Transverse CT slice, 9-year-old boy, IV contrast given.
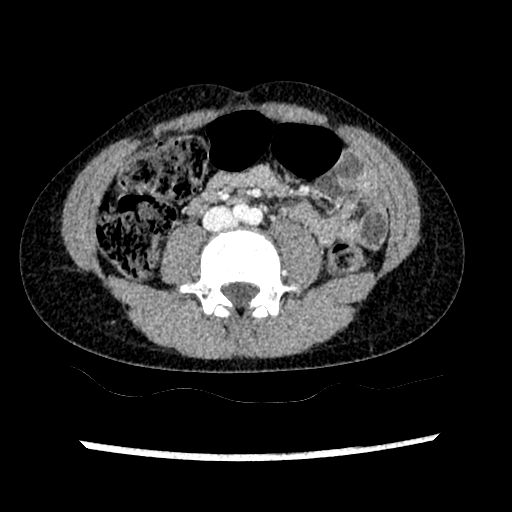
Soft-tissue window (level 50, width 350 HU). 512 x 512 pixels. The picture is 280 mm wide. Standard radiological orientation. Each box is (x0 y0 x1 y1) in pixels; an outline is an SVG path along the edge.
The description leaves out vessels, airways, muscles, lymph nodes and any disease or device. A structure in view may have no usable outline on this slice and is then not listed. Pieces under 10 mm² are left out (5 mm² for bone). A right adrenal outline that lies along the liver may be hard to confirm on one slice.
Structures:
[{"structure": "large intestine", "location": ["outline M239 109L258 110L279 122H300L329 128L341 140L342 154L328 171L310 180L291 174L269 152L243 171L228 172L209 167L198 190L181 207L177 222L163 244L154 273L144 280L127 279L103 257L94 238L98 208L105 194L117 187L120 166L133 152L157 140L185 133L203 137L204 126L209 121Z", "(325 242 369 275)"]},
{"structure": "small intestine", "location": ["outline M264 162L270 165L291 188L300 189L301 193L273 197L258 187L251 186L246 190L247 201L217 202L210 206L199 218L185 216L184 210L187 205L203 191L215 172L222 171L237 174Z", "outline M346 147L368 161L385 193L388 232L385 241L375 252L347 240L324 249L303 225L277 214L285 200H307L318 215L326 218L335 215L339 209L338 201L319 189L314 182L341 160Z"]},
{"structure": "bones", "location": ["outline M236 230L263 236L273 246L279 259L281 284L294 288L281 293L275 315L269 312L257 317L253 314L256 308L250 303L260 290L252 282L229 281L221 285L220 291L231 303L230 306H223L228 312L226 316L206 313L200 298L193 291L180 290L183 285H194L199 281L201 256L205 247L221 233Z"]},
{"structure": "skin surface", "location": ["outline M275 80L304 82L347 100L402 140L438 178L457 214L464 246L460 284L443 316L411 343L377 357L329 367L251 373H199L132 365L86 351L54 332L39 317L27 297L19 260L26 219L49 181L111 126L169 90L203 83L246 88Z"]}]